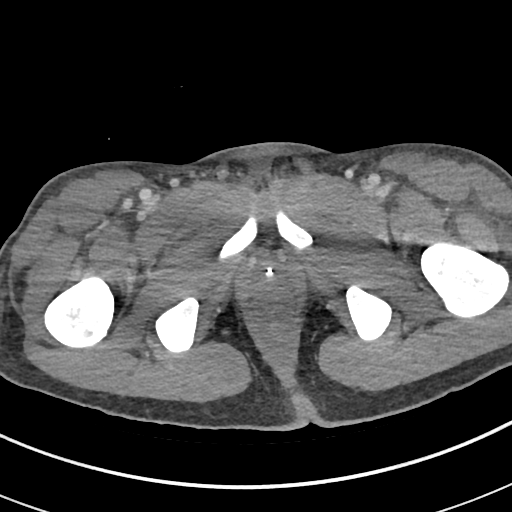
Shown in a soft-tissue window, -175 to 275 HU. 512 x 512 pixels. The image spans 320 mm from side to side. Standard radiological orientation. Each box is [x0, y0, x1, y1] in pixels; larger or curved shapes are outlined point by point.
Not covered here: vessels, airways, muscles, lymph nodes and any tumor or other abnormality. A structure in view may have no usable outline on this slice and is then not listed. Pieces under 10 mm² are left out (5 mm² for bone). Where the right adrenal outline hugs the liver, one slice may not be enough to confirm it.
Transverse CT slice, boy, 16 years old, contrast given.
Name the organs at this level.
Right proximal femur, rectum and left proximal femur.
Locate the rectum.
Outline 276,291 285,292 291,297 294,306 292,314 282,322 266,322 254,318 250,313 250,305 253,298 262,294.
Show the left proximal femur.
Outline 436,244 460,246 501,266 508,277 504,293 490,307 476,315 463,316 451,312 443,297 422,271 423,253.
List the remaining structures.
Right proximal femur: outline 89,278 98,278 108,287 113,299 111,321 106,334 100,340 82,347 67,345 47,328 44,315 57,297 77,283
Other bones: outline 188,297 195,299 198,304 193,341 188,349 180,352 172,352 161,342 157,334 155,324 162,314; outline 251,217 255,219 256,233 254,238 237,253 223,258 220,257 220,253 224,244 238,232; outline 280,211 294,224 310,235 312,240 311,243 305,247 298,248 281,235 276,221 276,216; outline 353,285 384,301 391,309 389,323 383,332 375,339 364,340 361,338 351,318 346,300 346,293
Outer skin contour: outline 261,142 295,142 335,152 407,142 446,144 477,152 509,171 510,368 399,415 345,427 310,426 292,431 194,429 125,419 26,389 1,378 0,247 34,196 49,180 87,164 118,160 179,164 227,148